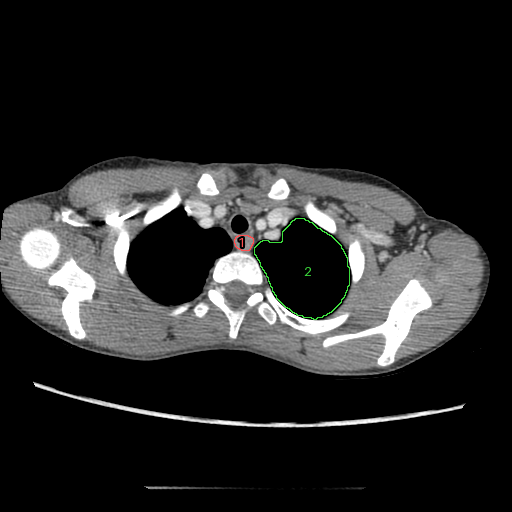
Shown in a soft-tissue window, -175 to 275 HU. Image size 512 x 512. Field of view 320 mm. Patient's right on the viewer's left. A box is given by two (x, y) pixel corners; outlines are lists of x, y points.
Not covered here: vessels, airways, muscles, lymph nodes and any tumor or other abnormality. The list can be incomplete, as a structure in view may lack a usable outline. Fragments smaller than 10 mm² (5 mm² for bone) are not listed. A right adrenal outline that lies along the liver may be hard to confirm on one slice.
Pediatric CT, axial slice, 10-year-old boy.
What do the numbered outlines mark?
1: esophagus
2: left lung
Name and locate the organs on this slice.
Spinal canal: (225, 280)-(248, 304)
Right lung: outline (179, 209) (203, 230) (223, 230) (231, 241) (231, 248) (213, 260) (201, 290) (192, 299) (180, 303) (161, 303) (134, 282) (128, 270) (128, 255) (132, 243) (151, 224)
Left lung: outline (295, 218) (304, 218) (331, 235) (347, 257) (349, 285) (345, 295) (331, 312) (316, 319) (297, 315) (276, 298) (254, 254) (254, 247) (262, 240) (280, 242) (282, 231)
Esophagus: (234, 235)-(253, 250)
Bones: (20, 229)-(59, 268); outline (71, 258) (93, 279) (95, 283) (91, 299) (85, 299) (79, 302) (79, 321) (85, 332) (85, 335) (82, 338) (75, 337) (70, 333) (61, 311) (62, 302) (68, 292) (61, 286) (50, 285) (48, 283) (49, 278); (114, 234)-(129, 273); outline (175, 191) (177, 192) (180, 199) (177, 205) (160, 217) (148, 223) (145, 223) (144, 218) (149, 210) (155, 206) (161, 205); (174, 307)-(186, 314); (194, 304)-(207, 317); (197, 173)-(218, 195); outline (211, 289) (219, 290) (224, 299) (224, 303) (231, 311) (234, 313) (243, 313) (243, 318) (241, 320) (235, 337) (231, 337) (229, 334) (230, 321) (228, 317) (209, 298) (208, 292); (213, 252)-(261, 284); (247, 292)-(262, 305); outline (268, 291) (285, 309) (292, 314) (306, 320) (327, 320) (345, 313) (347, 314) (347, 317) (336, 327) (316, 334) (305, 332) (283, 322) (276, 312) (274, 322) (270, 323) (258, 311) (258, 308) (263, 303) (267, 304) (274, 312) (275, 311) (274, 307) (270, 303) (266, 295); (268, 179)-(289, 199); outline (309, 203) (312, 204) (317, 210) (327, 215) (333, 220) (335, 224) (335, 230) (333, 232) (325, 229) (309, 217) (306, 211) (306, 206); outline (412, 279) (419, 282) (429, 296) (431, 305) (414, 316) (409, 331) (396, 350) (392, 362) (385, 365) (380, 365) (377, 362) (383, 353) (386, 340) (381, 333) (351, 338) (325, 347) (323, 345) (323, 342) (329, 337) (353, 334) (382, 324) (387, 319) (392, 304); (349, 240)-(364, 281)
Skin surface: outline (125, 156) (193, 162) (280, 163) (350, 169) (379, 176) (404, 191) (429, 214) (466, 232) (481, 246) (489, 265) (485, 294) (475, 314) (453, 337) (409, 365) (376, 377) (313, 373) (236, 349) (205, 350) (152, 361) (77, 349) (32, 322) (1, 291) (1, 216) (19, 200) (60, 188) (98, 162)